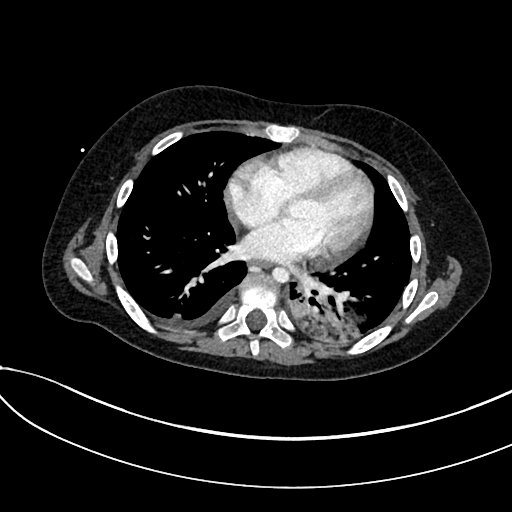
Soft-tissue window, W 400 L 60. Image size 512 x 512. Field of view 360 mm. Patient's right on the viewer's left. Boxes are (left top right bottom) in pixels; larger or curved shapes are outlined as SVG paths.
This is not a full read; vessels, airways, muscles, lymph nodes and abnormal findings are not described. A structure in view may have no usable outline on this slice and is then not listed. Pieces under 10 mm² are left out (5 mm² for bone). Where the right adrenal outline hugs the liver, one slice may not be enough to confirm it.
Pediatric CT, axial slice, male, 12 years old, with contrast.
Structures:
[{"structure": "right lung", "location": ["outline M204 132H233L264 138L276 146L245 159L230 172L221 192L227 221L235 239L225 244L223 251L218 247L215 249L218 255L189 279L177 298L188 297L191 288L205 281V274L229 262H243L245 274L197 317L185 319L179 312L163 317L141 305L124 282L118 265V222L145 166L179 140Z with a hole M199 179L206 182L204 188L197 184Z with a hole M169 267L173 270L170 274L160 273Z"]},
{"structure": "heart", "location": ["outline M287 145L336 154L363 171L373 186V216L366 243L352 257L326 272L297 274L269 259H244L237 248L238 237L224 200L226 185L246 160Z"]},
{"structure": "vertebral canal", "location": ["outline M254 310L261 311L265 316V324L259 329H253L249 327L246 322L247 316Z"]},
{"structure": "esophagus", "location": ["(247 260 273 269)"]},
{"structure": "left lung", "location": ["outline M362 163L385 179L402 210L409 229L411 256L409 279L397 303L378 325L364 331L362 318L352 305L354 298L350 292L337 291L320 280L321 274L332 273L362 248L370 233L375 190L370 178L359 166Z"]},
{"structure": "bone", "location": ["outline M75 258L81 261L85 266L91 276L90 280L80 275L73 267L72 260Z", "outline M109 233H111L114 236L117 246L116 258L111 263L108 259L106 252V238Z", "outline M128 180H130L132 183L131 190L125 201L120 206H118L117 198L119 191L123 184Z", "outline M118 286L137 304L146 318L148 324L153 329V331H150L140 326L126 311L118 296Z", "outline M176 132H179L181 134L177 140L169 144L157 153H153L154 147L161 140L170 134Z", "outline M251 287H260L274 294L275 301L271 307L275 312V320L278 327L291 339V343L289 345L282 347L269 337L260 335V331L266 325L268 320L265 313L259 307L253 308L245 316L244 321L249 333H241L225 340H222L219 336L218 331L220 329L230 325L237 319L238 312L244 303L243 293Z", "(220 306 235 321)", "(250 340 258 354)", "outline M274 125L283 128H294L297 130L298 133L290 141H277L264 134V130L267 127Z", "(278 311 293 329)", "outline M387 326L390 328L389 332L380 342L365 351L358 353L349 352L360 340L372 332Z", "outline M388 176H391L399 184L407 202V209L404 210L398 202L390 187Z", "outline M415 279L417 281V287L414 296L409 304L406 307H404V291L410 282Z", "outline M430 292H435L437 294V299L435 302L429 307L423 309L409 322H407L406 319L418 307L425 296Z", "outline M414 236H417L419 238L421 246L420 256L417 261L414 260L410 251V240Z"]},
{"structure": "body surface (skin)", "location": ["outline M183 86L228 88L290 104L365 106L406 123L439 155L481 222L491 262L489 282L481 298L441 340L416 358L377 373L331 381L245 377L190 367L142 351L97 325L64 315L54 306L44 287L42 258L52 222L74 171L90 147L127 111L155 94Z"]}]